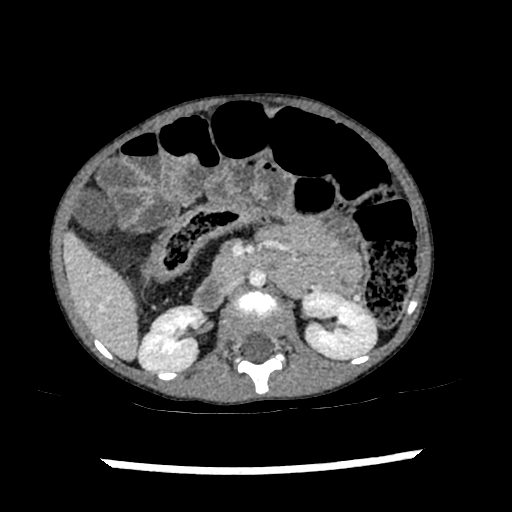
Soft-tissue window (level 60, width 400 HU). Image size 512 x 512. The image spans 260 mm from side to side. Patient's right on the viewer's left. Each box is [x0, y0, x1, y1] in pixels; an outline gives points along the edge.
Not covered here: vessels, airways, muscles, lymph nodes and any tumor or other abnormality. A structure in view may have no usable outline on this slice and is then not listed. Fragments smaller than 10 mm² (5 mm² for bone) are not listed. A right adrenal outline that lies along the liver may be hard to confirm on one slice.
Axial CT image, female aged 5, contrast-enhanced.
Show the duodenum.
Outline 217,274 220,275 223,279 224,295 221,302 215,309 211,311 206,311 194,304 192,300 194,293 198,286 207,277; [246, 256, 259, 269].
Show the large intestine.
Outline 210,205 254,208 267,214 271,222 237,227 212,237 203,246 192,267 174,280 155,282 148,279 142,269 159,235 184,214; outline 232,99 284,103 342,122 359,132 386,162 411,208 419,250 415,288 404,314 395,325 381,328 364,303 366,264 358,229 350,217 334,209 316,214 296,212 293,204 295,178 278,166 268,150 244,159 229,159 218,151 212,136 210,116 220,104.
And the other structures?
Liver: outline 69,229 119,276 133,296 137,317 137,344 135,356 130,361 120,358 106,347 85,324 74,306 63,259 64,236
Gallbladder: outline 85,187 95,187 102,191 113,206 114,221 112,226 106,231 95,232 86,229 77,221 72,213 72,206 76,196 79,191
Small intestine: outline 188,114 199,114 205,118 215,150 226,160 245,161 267,152 273,163 293,178 290,201 293,211 299,216 336,211 351,220 356,229 363,265 361,283 351,297 334,290 312,289 295,299 278,288 266,274 261,253 264,250 288,253 290,247 280,239 258,241 254,238 259,229 273,222 272,216 258,207 210,203 189,209 149,231 127,231 120,226 114,203 96,180 98,168 126,141
Right kidney: outline 183,305 196,307 205,318 205,321 196,328 184,325 176,328 173,332 175,341 190,337 195,341 198,348 195,360 189,367 180,371 151,372 144,369 139,363 138,351 150,326 164,312
Pancreas: outline 231,239 239,240 232,246 231,253 235,257 245,256 244,264 247,270 244,273 232,277 225,277 219,272 212,273 212,266 219,248 221,245
Spinal canal: outline 253,334 263,334 267,336 271,341 271,353 263,361 253,362 246,359 243,355 243,344 245,340
Left kidney: outline 317,291 328,291 346,298 360,306 372,318 377,329 377,341 371,350 351,359 335,360 325,357 309,345 304,332 311,322 319,323 330,333 341,325 337,315 309,319 301,317 303,297
Skeleton: [95, 340, 111, 358]; [158, 372, 176, 380]; outline 256,291 262,294 269,295 275,301 275,308 269,310 265,314 259,315 255,310 246,313 238,307 238,300 244,294; outline 278,354 282,355 283,357 281,361 281,368 276,369 269,374 267,380 267,391 263,393 258,393 256,391 255,384 250,376 245,372 238,371 237,366 239,362 237,360 245,360 258,365 275,357; [352, 356, 368, 364]
Outer skin contour: outline 230,95 282,95 308,100 332,110 384,144 406,168 423,201 433,245 433,271 421,318 395,354 367,375 337,391 305,399 234,406 166,399 128,383 98,363 74,336 58,304 50,273 50,232 60,198 78,170 101,148 126,136 157,114 195,100